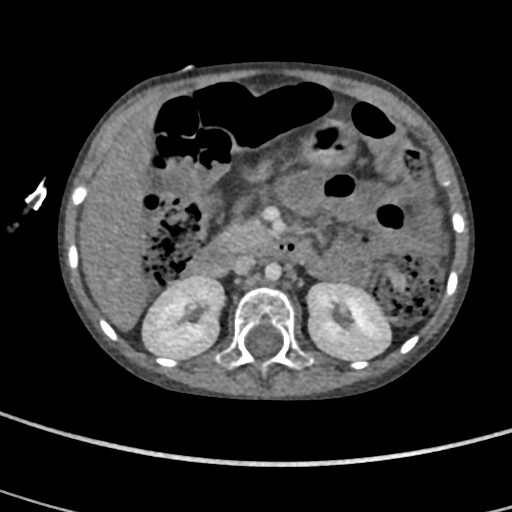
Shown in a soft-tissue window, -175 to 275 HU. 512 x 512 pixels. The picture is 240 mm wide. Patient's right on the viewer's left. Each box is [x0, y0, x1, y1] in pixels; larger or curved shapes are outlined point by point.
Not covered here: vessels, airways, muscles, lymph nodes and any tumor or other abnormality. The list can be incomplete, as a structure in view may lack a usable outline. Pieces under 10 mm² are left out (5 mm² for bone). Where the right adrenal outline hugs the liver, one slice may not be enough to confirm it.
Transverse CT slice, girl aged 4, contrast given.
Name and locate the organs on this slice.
[{"structure": "spinal canal", "location": ["[245, 324, 282, 358]"]},
{"structure": "liver", "location": ["outline 158,100 161,101 150,127 150,158 137,214 138,254 145,304 133,324 121,330 104,312 86,278 80,245 81,222 93,178 110,148 136,115"]},
{"structure": "gallbladder", "location": ["[149, 170, 189, 192]"]},
{"structure": "stomach", "location": ["[302, 118, 357, 170]"]},
{"structure": "pancreas", "location": ["[220, 219, 273, 252]"]},
{"structure": "duodenum", "location": ["[189, 243, 233, 276]"]},
{"structure": "small intestine", "location": ["[231, 194, 251, 214]", "[238, 156, 276, 183]", "outline 311,167 331,172 346,170 360,180 378,179 387,185 403,185 420,200 434,202 445,213 443,230 449,235 447,253 441,260 414,249 390,253 376,262 366,287 345,281 317,279 290,259 253,256 253,250 287,236 310,236 324,254 331,247 342,230 342,223 332,215 295,212 280,201 275,190 276,181 282,174"]},
{"structure": "large intestine", "location": ["outline 222,80 235,80 258,93 279,84 310,80 333,92 335,108 329,115 258,149 235,154 232,165 211,191 221,199 222,207 211,219 202,250 182,276 172,279 154,297 148,298 140,250 142,194 148,189 163,194 185,195 192,189 190,176 182,168 159,171 146,179 153,154 156,116 168,98", "outline 357,99 371,102 393,116 405,127 408,139 426,152 434,187 432,199 421,198 408,185 387,182 376,173 370,148 349,120 350,105", "outline 405,251 418,252 432,258 441,269 442,286 439,300 426,317 420,321 398,324 388,318 370,293 370,283 374,270 381,260"]},
{"structure": "right kidney", "location": ["outline 191,276 213,278 221,285 224,301 219,312 217,337 210,347 189,359 155,355 144,346 141,338 146,313 169,286"]},
{"structure": "left kidney", "location": ["outline 321,282 355,286 376,302 391,334 390,341 382,352 369,359 345,360 323,351 314,343 308,331 307,295 313,285"]},
{"structure": "bones", "location": ["[69, 246, 77, 267]", "[73, 187, 86, 203]", "[100, 320, 116, 339]", "[157, 358, 175, 366]", "outline 261,288 276,290 286,297 293,311 293,339 305,355 311,356 311,366 297,368 271,361 283,347 283,335 273,325 254,326 245,334 243,343 252,361 241,363 232,369 225,369 219,365 216,359 217,352 229,348 234,341 236,310 241,300 251,291", "[354, 362, 365, 367]", "[401, 336, 417, 352]", "[447, 273, 457, 294]", "[453, 213, 463, 232]"]},
{"structure": "skin surface", "location": ["outline 248,61 341,66 391,83 409,96 438,127 463,174 471,202 475,237 473,266 464,299 449,329 427,355 399,377 370,391 309,401 223,399 171,391 136,376 108,355 82,322 66,291 57,252 59,202 76,157 100,118 124,93 154,76 190,66"]}]